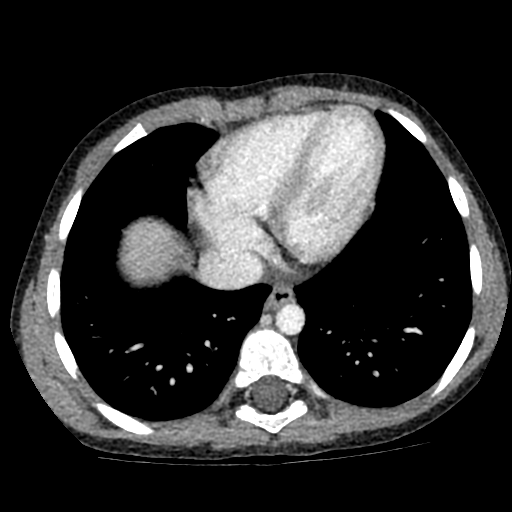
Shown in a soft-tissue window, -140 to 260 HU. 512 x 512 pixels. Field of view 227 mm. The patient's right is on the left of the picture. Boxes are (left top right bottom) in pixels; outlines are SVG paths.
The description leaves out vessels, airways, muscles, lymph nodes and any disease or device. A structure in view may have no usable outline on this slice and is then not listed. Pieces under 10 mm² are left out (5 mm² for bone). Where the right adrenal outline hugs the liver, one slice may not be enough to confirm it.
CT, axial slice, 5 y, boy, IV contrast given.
Anatomy:
Right lung: outline M179 124H195L212 134L211 142L187 175L183 195L184 220L180 222L153 208L130 217L118 228L115 236L110 261L112 274L128 294L136 297L162 292L185 280L220 292H235L258 284L269 287V291L261 303L257 320L241 339L233 368L214 398L187 415L148 419L109 403L90 384L80 368L62 323V270L66 245L82 200L106 165L138 140L160 128Z with a hole M206 338L218 347L213 354L203 345Z with a hole M137 341L149 343L130 354L123 353Z. The liver is at outline M141 217L157 218L175 227L192 245L196 255L195 261L187 268L151 285L140 286L127 281L118 266L120 236L127 224Z. Heart: outline M330 104L354 105L367 110L381 131L383 151L379 176L369 209L359 227L331 258L312 269L269 272L249 285L234 289H215L205 284L197 273L199 254L190 231L187 210L188 183L201 157L220 138L248 122L280 112Z. Vertebral canal: (250 375 288 411). Esophagus at (264 284 293 311). Bone: (47 269 59 316); (54 332 76 377); outline M79 190L81 191V194L77 211L66 236L63 239H61L59 236V225L63 213L70 200Z; outline M97 404H103L108 406L136 420L148 427L151 430V432L147 434H137L125 430L108 419L99 410Z; (114 124 146 151); outline M265 329L278 333L288 342L302 377L299 382H293L269 373L260 376L247 385L238 386L235 379L240 371L245 370L240 366L244 343L251 334Z; outline M296 401H301L306 407V411L300 416L288 422L276 432L268 431L265 428L249 421L243 420L236 415V412L244 405L249 406L259 414L275 415L285 411Z; outline M390 110H393L405 116L418 126L426 138L425 141H422L413 135L391 114L389 111Z; outline M470 328H473L474 335L472 345L466 358L451 380L441 390L437 393H434L448 365L454 357L467 331Z; (448 177 468 216); (470 245 482 293). Body surface (skin) at outline M303 73L362 76L403 92L433 117L471 171L510 247L511 264L507 299L510 303L481 374L460 400L431 422L399 439L369 447L305 456L192 460L121 455L88 445L66 426L38 389L22 358L12 328V301L20 270L62 166L94 127L146 96L175 88L232 86Z.